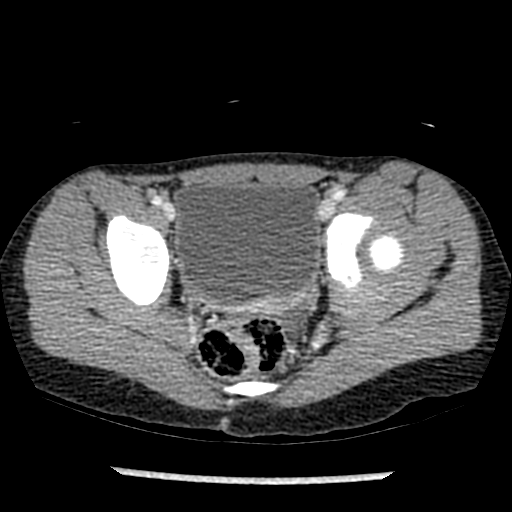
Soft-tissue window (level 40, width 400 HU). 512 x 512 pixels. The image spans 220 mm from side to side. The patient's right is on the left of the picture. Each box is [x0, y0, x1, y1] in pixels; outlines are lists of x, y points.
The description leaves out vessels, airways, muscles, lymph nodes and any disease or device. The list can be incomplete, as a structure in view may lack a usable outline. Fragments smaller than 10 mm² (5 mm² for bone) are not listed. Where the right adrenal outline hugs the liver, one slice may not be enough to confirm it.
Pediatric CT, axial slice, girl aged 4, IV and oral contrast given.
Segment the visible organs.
Urinary bladder: outline 201,185 282,185 315,189 316,269 310,283 296,293 237,306 213,307 192,299 181,280 176,204 181,187
Rectum: outline 236,312 268,314 285,327 293,340 294,348 283,369 245,380 218,379 202,369 197,357 200,331 213,318
Left femoral head: outline 382,237 392,238 397,242 400,249 401,254 398,263 389,269 379,269 375,265 372,257 372,246 377,239
Other bones: outline 121,215 158,232 167,249 168,269 162,290 148,304 138,305 128,298 120,290 114,278 107,247 107,231 114,217; [225, 382, 276, 396]; outline 344,213 369,216 371,218 369,226 364,229 354,249 360,275 355,285 350,287 341,280 337,280 331,276 328,270 327,260 327,229 336,216
Outer skin contour: outline 236,152 396,156 433,168 466,188 485,212 510,262 510,303 488,361 473,385 455,395 420,401 373,425 299,437 236,437 160,426 88,409 42,389 22,359 1,303 4,299 1,247 29,209 61,180 91,166 159,162